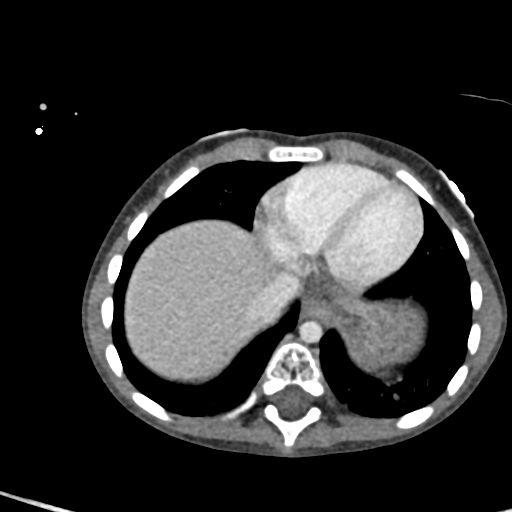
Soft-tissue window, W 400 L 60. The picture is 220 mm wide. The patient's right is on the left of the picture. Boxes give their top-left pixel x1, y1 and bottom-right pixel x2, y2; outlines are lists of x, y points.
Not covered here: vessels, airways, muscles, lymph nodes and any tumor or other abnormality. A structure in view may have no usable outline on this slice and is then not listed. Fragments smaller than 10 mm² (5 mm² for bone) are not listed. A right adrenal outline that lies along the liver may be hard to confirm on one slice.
Transverse CT slice, 3 y, male, with contrast.
Structures:
[{"structure": "right lung", "location": ["outline [233, 162, 294, 162, 297, 166, 262, 192, 248, 226, 226, 217, 197, 217, 164, 229, 143, 247, 127, 278, 121, 306, 123, 338, 129, 353, 158, 380, 191, 390, 198, 389, 218, 379, 244, 349, 293, 311, 296, 319, 292, 328, 277, 341, 257, 380, 242, 400, 214, 413, 180, 413, 142, 392, 124, 370, 114, 342, 114, 292, 126, 252, 161, 204, 205, 170]"]},
{"structure": "liver", "location": ["outline [196, 221, 226, 222, 248, 232, 277, 266, 278, 272, 243, 311, 248, 324, 260, 321, 266, 327, 252, 336, 218, 372, 202, 381, 189, 383, 156, 373, 136, 355, 128, 340, 125, 302, 134, 269, 152, 243, 175, 228]"]},
{"structure": "heart", "location": ["outline [323, 164, 350, 164, 373, 170, 404, 185, 420, 205, 422, 233, 407, 259, 393, 273, 358, 293, 345, 292, 318, 274, 282, 265, 269, 255, 255, 234, 255, 211, 262, 196, 297, 172]"]},
{"structure": "spinal canal", "location": ["outline [288, 388, 294, 388, 301, 391, 307, 399, 307, 405, 304, 410, 293, 417, 287, 417, 283, 415, 280, 412, 277, 401, 280, 393]"]},
{"structure": "esophagus", "location": ["x1=303 y1=300 x2=333 y2=318"]},
{"structure": "left lung", "location": ["outline [423, 203, 435, 211, 449, 231, 469, 280, 471, 315, 463, 360, 443, 390, 424, 405, 391, 416, 359, 413, 351, 409, 347, 401, 340, 400, 330, 386, 322, 368, 320, 343, 330, 331, 334, 332, 346, 358, 357, 372, 390, 389, 400, 384, 423, 356, 432, 332, 429, 306, 410, 291, 376, 293, 401, 271, 422, 240, 425, 230]"]},
{"structure": "stomach", "location": ["outline [347, 296, 373, 301, 401, 299, 420, 304, 427, 316, 427, 331, 418, 354, 407, 363, 380, 367, 373, 371, 359, 367, 349, 357, 335, 320, 334, 300]"]},
{"structure": "spleen", "location": ["x1=376 y1=369 x2=391 y2=376"]},
{"structure": "bones", "location": ["x1=102 y1=299 x2=113 y2=325", "x1=106 y1=346 x2=121 y2=374", "x1=108 y1=256 x2=121 y2=281", "x1=128 y1=214 x2=146 y2=237", "x1=133 y1=393 x2=166 y2=419", "x1=167 y1=168 x2=196 y2=194", "outline [252, 393, 255, 393, 256, 396, 249, 407, 243, 410, 233, 419, 226, 417, 228, 414, 239, 408, 242, 404, 244, 404, 249, 399]", "outline [286, 344, 298, 344, 309, 352, 319, 374, 318, 381, 322, 388, 319, 394, 314, 395, 297, 383, 287, 384, 272, 393, 265, 391, 264, 385, 268, 380, 268, 367, 278, 350]", "outline [269, 406, 272, 406, 276, 410, 278, 416, 286, 422, 294, 422, 300, 420, 310, 410, 314, 408, 318, 410, 319, 415, 314, 421, 305, 426, 297, 434, 293, 442, 288, 445, 284, 440, 284, 436, 281, 430, 266, 415, 265, 411, 266, 408]", "outline [275, 148, 315, 148, 320, 152, 321, 155, 317, 159, 308, 161, 295, 159, 277, 161, 272, 159, 270, 156, 271, 151]", "outline [400, 171, 404, 171, 412, 176, 425, 189, 430, 197, 430, 200, 428, 201, 422, 197, 401, 179, 398, 176, 398, 173]", "x1=399 y1=408 x2=431 y2=427", "x1=448 y1=367 x2=466 y2=393", "x1=454 y1=231 x2=468 y2=256", "x1=468 y1=326 x2=479 y2=351", "x1=470 y1=283 x2=481 y2=307"]},
{"structure": "skin surface", "location": ["outline [235, 129, 288, 134, 356, 132, 376, 136, 416, 152, 444, 173, 460, 191, 509, 300, 510, 326, 476, 387, 442, 420, 412, 437, 381, 447, 307, 457, 263, 456, 210, 448, 170, 435, 130, 411, 106, 385, 92, 361, 82, 326, 86, 282, 102, 242, 126, 202, 161, 164, 201, 138]"]}]